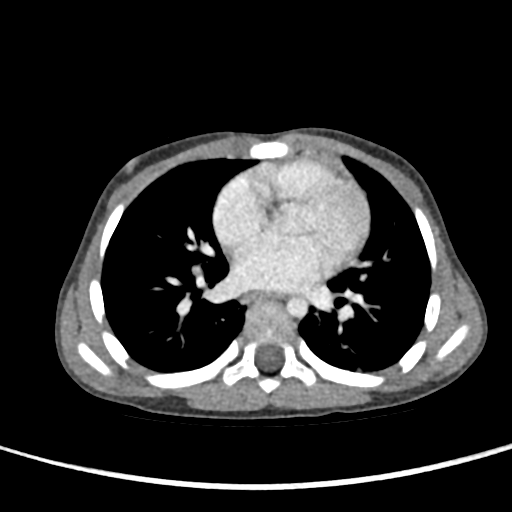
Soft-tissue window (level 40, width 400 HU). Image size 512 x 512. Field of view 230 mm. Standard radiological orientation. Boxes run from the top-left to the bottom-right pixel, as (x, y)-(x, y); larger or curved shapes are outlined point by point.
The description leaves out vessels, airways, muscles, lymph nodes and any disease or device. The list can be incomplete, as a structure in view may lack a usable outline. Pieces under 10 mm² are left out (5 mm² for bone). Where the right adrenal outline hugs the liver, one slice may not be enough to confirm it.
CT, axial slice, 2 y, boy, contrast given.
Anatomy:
- Right lung: outline (221, 159) (250, 163) (219, 188) (211, 207) (211, 228) (227, 264) (227, 272) (217, 281) (209, 280) (203, 263) (199, 261) (189, 269) (192, 285) (173, 275) (166, 275) (163, 279) (182, 293) (174, 308) (178, 332) (196, 301) (213, 305) (232, 301) (242, 309) (243, 322) (226, 347) (204, 365) (168, 370) (148, 367) (127, 351) (106, 314) (102, 272) (110, 240) (126, 210) (151, 184) (185, 164) with a hole (188, 225) (197, 237) (206, 239) (216, 250) (214, 258) (189, 252) (183, 246); 38.9 cm²
- Heart: outline (278, 160) (316, 162) (341, 172) (358, 186) (368, 210) (367, 232) (354, 257) (331, 277) (301, 290) (268, 289) (249, 282) (229, 261) (214, 226) (216, 203) (226, 185) (255, 166); 32.3 cm²
- Spinal canal: (256, 345)-(282, 371)
- Esophagus: (256, 291)-(284, 299)
- Left lung: outline (349, 163) (365, 166) (377, 173) (399, 195) (415, 220) (429, 263) (429, 288) (419, 331) (397, 360) (376, 369) (329, 363) (310, 348) (300, 333) (300, 324) (307, 316) (313, 316) (319, 323) (324, 313) (334, 317) (335, 332) (339, 338) (345, 324) (355, 319) (356, 306) (374, 322) (378, 320) (370, 311) (382, 308) (379, 304) (369, 303) (361, 292) (347, 285) (342, 289) (330, 286) (331, 282) (352, 271) (357, 272) (359, 282) (364, 282) (378, 262) (386, 263) (391, 259) (387, 250) (378, 259) (362, 256) (372, 233) (372, 209) (368, 193) (349, 168); 25.3 cm²
- Thymus: outline (307, 152) (322, 153) (333, 156) (342, 164) (349, 175) (331, 164) (305, 158) (303, 155)
- Bones: (78, 343)-(109, 374); (89, 280)-(103, 321); (100, 205)-(123, 255); (103, 332)-(127, 367); outline (234, 341) (237, 343) (237, 354) (212, 377) (208, 379) (188, 386) (176, 388) (160, 387) (151, 383) (148, 379) (149, 376) (188, 372) (207, 366) (221, 356); outline (252, 343) (255, 344) (253, 364) (257, 370) (257, 375) (254, 377) (246, 375) (236, 380) (230, 385) (227, 384) (224, 381) (224, 373) (226, 369) (237, 364) (243, 358) (245, 348); (251, 142)-(287, 158); (259, 379)-(278, 392); outline (285, 346) (291, 347) (296, 360) (312, 372) (315, 378) (312, 384) (307, 385) (303, 380) (294, 375) (284, 377) (281, 374) (281, 371) (286, 360) (284, 347); outline (302, 341) (315, 356) (326, 364) (349, 372) (356, 372) (380, 377) (382, 378) (381, 382) (375, 386) (364, 387) (343, 384) (323, 377) (301, 355) (299, 347); (400, 342)-(425, 372); outline (417, 209) (424, 215) (427, 220) (433, 236) (436, 254) (435, 266) (432, 265) (430, 260) (425, 241) (416, 218); (425, 295)-(440, 330); (438, 326)-(467, 358)
- Skin surface: outline (304, 127) (338, 130) (378, 144) (403, 158) (421, 176) (485, 311) (485, 341) (470, 366) (441, 389) (402, 405) (293, 419) (228, 420) (162, 415) (102, 399) (76, 383) (64, 368) (56, 348) (58, 297) (93, 210) (114, 175) (136, 156) (191, 136) (226, 131) (265, 133)